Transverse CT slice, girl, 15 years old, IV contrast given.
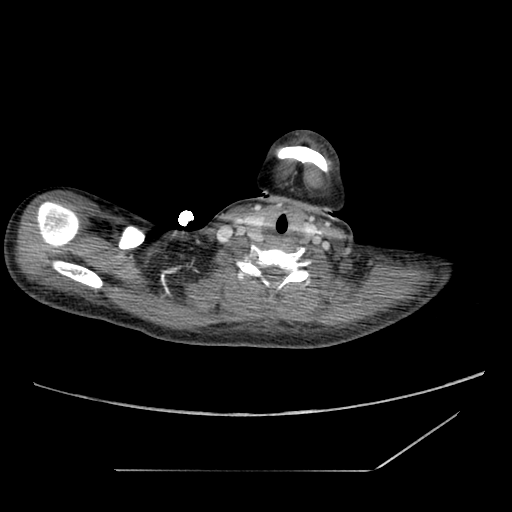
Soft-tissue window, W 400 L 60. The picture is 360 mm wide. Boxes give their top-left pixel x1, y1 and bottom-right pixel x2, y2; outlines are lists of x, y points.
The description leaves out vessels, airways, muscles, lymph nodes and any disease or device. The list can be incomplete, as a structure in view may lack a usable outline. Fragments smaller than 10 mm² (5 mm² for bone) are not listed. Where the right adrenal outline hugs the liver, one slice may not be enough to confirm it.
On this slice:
| Organ or tissue | Where |
|---|---|
| Spinal canal | x1=267 y1=267 x2=281 y2=280 |
| Skeleton | x1=38 y1=202 x2=78 y2=246; outline [56, 261, 74, 264, 86, 268, 93, 272, 101, 280, 102, 284, 99, 287, 93, 287, 75, 280, 55, 269, 53, 264]; x1=119 y1=226 x2=143 y2=249; x1=238 y1=261 x2=260 y2=275; outline [252, 246, 255, 246, 261, 251, 270, 249, 281, 250, 285, 253, 294, 253, 299, 251, 301, 254, 296, 261, 298, 263, 308, 263, 306, 265, 299, 265, 297, 269, 299, 271, 306, 271, 308, 276, 300, 282, 288, 282, 279, 287, 286, 277, 290, 274, 291, 271, 277, 264, 268, 265, 259, 263, 259, 256, 257, 252, 252, 249]; outline [288, 146, 303, 146, 316, 151, 326, 161, 327, 169, 323, 170, 312, 162, 302, 162, 294, 158, 279, 157, 278, 152, 282, 148] |
| Outer skin contour | outline [300, 130, 318, 134, 335, 151, 344, 191, 340, 214, 359, 241, 424, 252, 447, 263, 447, 280, 426, 307, 373, 333, 324, 347, 198, 345, 159, 339, 107, 321, 50, 307, 18, 288, 8, 273, 0, 248, 3, 233, 17, 207, 40, 190, 76, 188, 162, 228, 173, 228, 183, 221, 200, 226, 227, 206, 251, 197, 258, 188, 260, 168, 271, 146, 282, 136] |